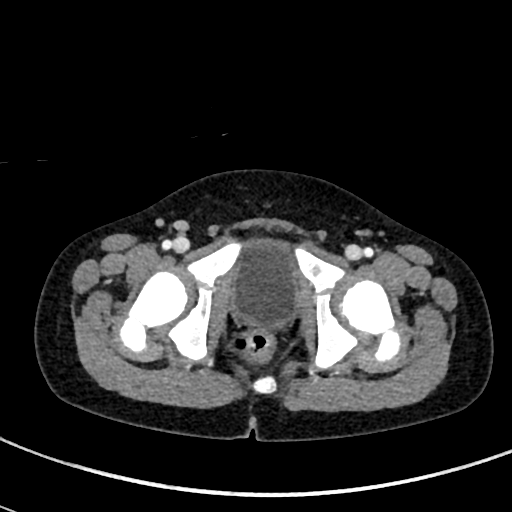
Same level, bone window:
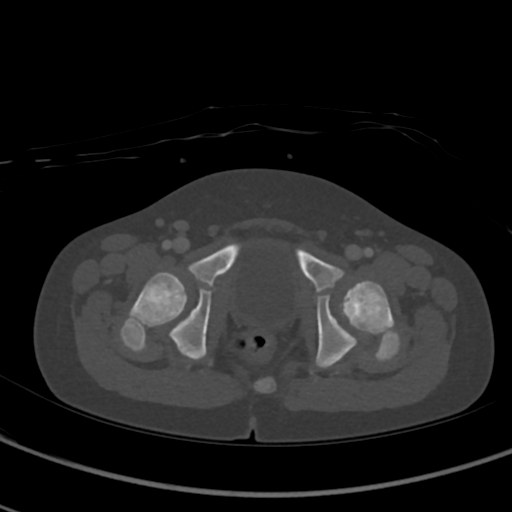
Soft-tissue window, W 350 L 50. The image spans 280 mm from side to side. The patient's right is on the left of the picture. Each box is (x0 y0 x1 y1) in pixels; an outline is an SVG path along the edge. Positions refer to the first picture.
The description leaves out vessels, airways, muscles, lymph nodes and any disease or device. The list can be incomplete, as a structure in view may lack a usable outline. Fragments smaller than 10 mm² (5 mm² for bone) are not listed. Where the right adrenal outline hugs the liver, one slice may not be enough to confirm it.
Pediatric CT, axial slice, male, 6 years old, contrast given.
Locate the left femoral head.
Outline M363 281H372L381 286L393 318V325L390 329L399 336L400 348L398 352L385 361L379 360L375 355L382 335H375L354 328L342 309V301L348 290Z.
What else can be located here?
Right femoral head: outline M162 271L174 275L183 284L186 293L185 306L175 318L159 325L147 326L145 328V345L141 349L132 350L125 345L120 332L145 283L153 275Z
Rectum: (227 329 275 366)
Urinary bladder: outline M255 242L280 244L291 256L297 280V304L291 319L282 325H251L239 319L233 310V284L240 253L247 244Z
Other bones: outline M200 288L211 291L210 311L205 333L206 353L198 359H192L181 353L169 333L179 322L186 318L197 305L200 296Z; outline M232 243L239 245L238 253L235 260L227 271L215 277L213 280V284L211 286L197 279L188 269V267L192 263Z; (255 378 272 391); outline M297 249H302L322 261L339 268L343 272V275L334 282L332 287H327L317 292L313 283L303 274L300 269L296 255Z; outline M326 294L329 295L328 305L330 313L336 319L338 324L355 338L356 343L334 363L327 367H320L316 364V355L318 351V326L316 316L317 297L319 295Z
Outer skin contour: outline M240 169L285 170L326 180L459 256L481 286L493 335L491 371L479 396L452 415L410 427L357 437L290 443L202 439L151 431L82 411L56 396L38 364L34 323L42 287L62 250L82 234L137 212L190 182Z